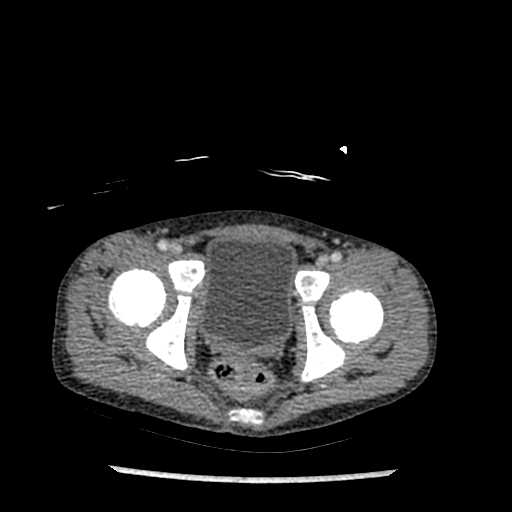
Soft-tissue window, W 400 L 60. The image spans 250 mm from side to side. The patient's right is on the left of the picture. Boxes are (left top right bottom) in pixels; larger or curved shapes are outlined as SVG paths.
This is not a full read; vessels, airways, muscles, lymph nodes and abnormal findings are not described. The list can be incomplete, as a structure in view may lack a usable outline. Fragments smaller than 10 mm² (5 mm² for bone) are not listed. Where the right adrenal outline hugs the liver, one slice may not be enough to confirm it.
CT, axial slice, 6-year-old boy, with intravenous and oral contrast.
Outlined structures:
- Urinary bladder: outline M226 237L293 244L289 331L281 339L245 346L207 338L198 332V313L210 273L208 245Z
- Rectum: (208 357 276 395)
- Right proximal femur: outline M139 269L151 272L160 280L165 292V299L158 314L151 321L144 325H128L113 315L109 306V294L119 276Z
- Left proximal femur: (330 291 383 342)
- Other bones: outline M179 295L190 297L187 323L185 325L183 339V350L187 364L184 369H178L167 364L151 352L146 346V340L150 333L164 322L168 321L175 313L179 301Z; (168 260 204 292); (229 409 264 425); (295 270 329 302); outline M308 305L313 307L321 331L343 350L344 359L340 366L322 376L303 381L302 372L307 357V341L302 307Z
- Outer skin contour: outline M236 208L268 210L302 218L384 246L409 262L427 285L437 324L435 358L421 384L388 405L340 423L276 437H240L192 429L109 407L65 387L52 361V332L58 290L74 259L93 242L121 230L166 218Z